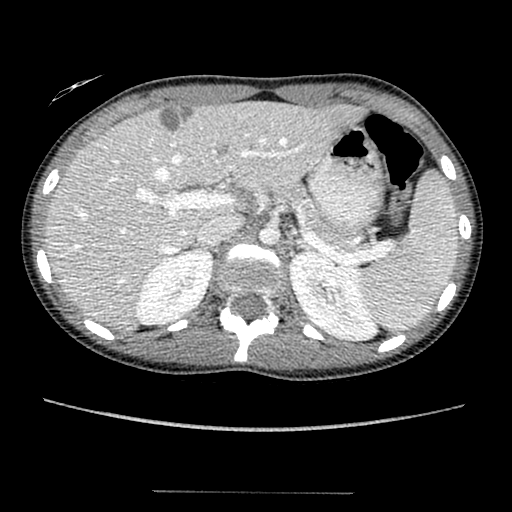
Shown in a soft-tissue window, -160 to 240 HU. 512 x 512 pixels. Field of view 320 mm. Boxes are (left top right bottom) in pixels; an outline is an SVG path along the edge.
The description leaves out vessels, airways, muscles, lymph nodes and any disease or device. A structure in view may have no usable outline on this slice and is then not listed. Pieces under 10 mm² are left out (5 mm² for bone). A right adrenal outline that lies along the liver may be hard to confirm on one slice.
Axial CT image, girl, 16 years old, IV and oral contrast given.
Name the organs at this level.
Liver, right kidney, right adrenal gland, spinal canal, pancreas, left kidney, left adrenal gland, stomach, spleen and large intestine.
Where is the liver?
Outline M244 101L302 107L347 104L362 107L368 113L338 134L294 184L263 193L225 213L209 217L189 245L152 266L139 284L134 303L138 324L132 330L114 329L79 310L58 282L46 244L50 206L77 154L113 126L143 112L177 105Z.
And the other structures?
- Right kidney: outline M196 249L205 250L212 256L211 276L198 304L177 319L164 324L140 323L136 317V307L142 284L148 273L164 259Z
- Right adrenal gland: (201 246 220 254)
- Spinal canal: outline M244 292H255L259 294L265 302V307L263 311L255 317H245L239 314L233 306L234 299L239 294Z
- Pancreas: outline M301 183L305 185L307 193L325 225L341 236L350 237L357 246L356 250L352 252L341 251L318 237L312 230L304 206L299 200L293 199L284 201L277 197V194L288 192Z
- Left kidney: outline M303 252L323 254L335 267L352 264L358 268L361 298L377 327L374 336L364 340L343 339L326 332L307 316L294 293L289 273L292 258Z
- Left adrenal gland: (296 239 312 250)
- Stomach: outline M355 126L364 130L375 148L383 171L385 193L375 220L362 231L348 234L333 229L324 220L309 190L307 175L336 139Z
- Spleen: outline M428 170L438 172L449 189L456 215V257L447 282L427 312L410 328L391 332L378 323L366 305L362 272L389 255L403 240L418 182Z
- Large intestine: outline M372 113L383 114L404 126L424 148L423 161L410 180V196L403 209V222L399 226L392 225L389 221L391 189L386 178L384 163L376 145L363 126L364 119Z
- Bones: outline M39 250H42L45 253L47 262L49 264L51 276L50 282L45 280L39 270L37 262V255Z; (43 170 58 194); outline M87 319L107 329L111 333L113 338L106 339L92 332L86 327L84 323V321Z; (168 319 187 331); outline M226 307L229 308L232 314L239 316L247 325L257 319L260 320L264 317L266 318L270 314V312H272L277 317V324L273 329V333L260 334L249 343L246 351L247 356L244 361H236L234 359V356L239 347V340L233 331L224 328L220 320L221 312Z; outline M238 244H253L263 249L272 251L279 260V265L276 266L273 263L266 260L262 261L260 259H250L248 257L242 259L237 257L228 259L229 251L231 248Z; (263 289 269 293); (303 324 323 339); outline M398 335H403L405 337V339L398 346L387 351L382 352L378 350L382 343Z; outline M450 283H453L455 285V292L447 305L443 309L439 310L437 308L439 298L448 284Z; (441 156 456 179); (458 215 470 238)
- Skin surface: outline M339 73L363 74L384 80L414 98L453 143L477 191L483 238L475 279L455 319L427 348L393 367L325 383L285 381L245 371L170 375L136 369L102 357L80 344L53 319L36 295L26 273L21 246L22 214L30 184L41 162L75 122L114 95L159 78L192 74L296 76Z